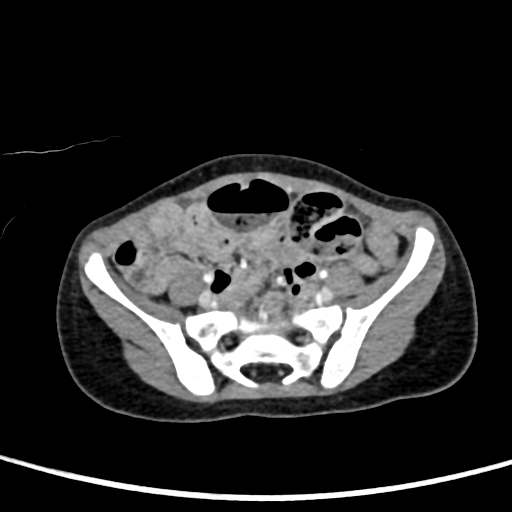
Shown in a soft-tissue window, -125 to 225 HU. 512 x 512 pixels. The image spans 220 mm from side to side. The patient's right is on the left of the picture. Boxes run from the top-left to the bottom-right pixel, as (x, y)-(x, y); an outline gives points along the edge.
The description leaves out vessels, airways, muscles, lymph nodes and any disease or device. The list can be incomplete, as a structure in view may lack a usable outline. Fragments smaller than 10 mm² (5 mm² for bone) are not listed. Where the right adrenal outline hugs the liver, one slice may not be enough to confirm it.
Axial CT image, 2-year-old girl, with contrast.
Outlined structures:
| Structure | Location |
|---|---|
| Small bowel | outline (196, 202) (202, 203) (221, 228) (235, 234) (251, 234) (279, 222) (288, 241) (302, 257) (294, 264) (274, 270) (257, 291) (243, 298) (234, 309) (223, 308) (209, 291) (214, 271) (187, 269) (178, 274) (164, 292) (155, 295) (133, 287) (113, 260) (115, 249) (134, 228) (162, 206) (174, 203) (183, 207) with a hole (172, 250) (190, 257) (204, 255) (222, 263) (231, 262) (237, 252) (252, 263) (245, 268) (215, 270) (178, 256) (161, 259) (165, 252) |
| Large bowel | outline (248, 178) (267, 180) (289, 194) (308, 190) (338, 194) (345, 202) (345, 211) (362, 226) (378, 223) (394, 232) (398, 248) (396, 265) (378, 274) (363, 274) (349, 263) (322, 267) (317, 272) (318, 283) (313, 299) (281, 323) (274, 323) (264, 309) (263, 297) (268, 292) (284, 292) (286, 278) (283, 269) (295, 266) (305, 255) (291, 243) (278, 219) (241, 233) (221, 225) (206, 205) (207, 196) (217, 187) |
| Rectum | (237, 297)-(259, 320) |
| Bone | outline (94, 253) (100, 255) (105, 270) (116, 287) (137, 308) (153, 318) (179, 325) (185, 344) (205, 361) (213, 383) (213, 390) (210, 393) (195, 394) (183, 384) (178, 377) (171, 356) (152, 328) (135, 312) (109, 295) (88, 277) (85, 266); outline (211, 311) (230, 312) (234, 316) (238, 326) (244, 320) (248, 323) (259, 325) (259, 327) (252, 331) (245, 331) (239, 327) (231, 329) (221, 334) (211, 349) (205, 350) (201, 344) (188, 333) (186, 329) (186, 320) (191, 316) (197, 316); outline (272, 334) (281, 337) (297, 348) (315, 343) (321, 351) (317, 364) (307, 375) (300, 376) (285, 384) (283, 380) (294, 371) (290, 364) (262, 360) (244, 363) (240, 366) (239, 372) (256, 385) (251, 387) (225, 374) (211, 359) (215, 352) (221, 355) (233, 352) (252, 335); (294, 306)-(341, 343); outline (418, 228) (424, 228) (433, 236) (433, 243) (423, 267) (374, 318) (363, 337) (349, 372) (333, 387) (324, 386) (322, 383) (324, 366) (332, 347) (342, 336) (342, 328) (347, 317) (346, 310) (367, 307) (379, 299) (398, 280) (410, 260) |
| Body surface (skin) | outline (245, 153) (290, 155) (319, 162) (383, 192) (422, 202) (442, 217) (467, 263) (478, 318) (473, 357) (454, 383) (430, 395) (350, 413) (300, 418) (239, 418) (196, 424) (157, 422) (116, 413) (81, 390) (65, 364) (56, 325) (60, 278) (76, 237) (95, 219) (190, 168) (219, 157) |